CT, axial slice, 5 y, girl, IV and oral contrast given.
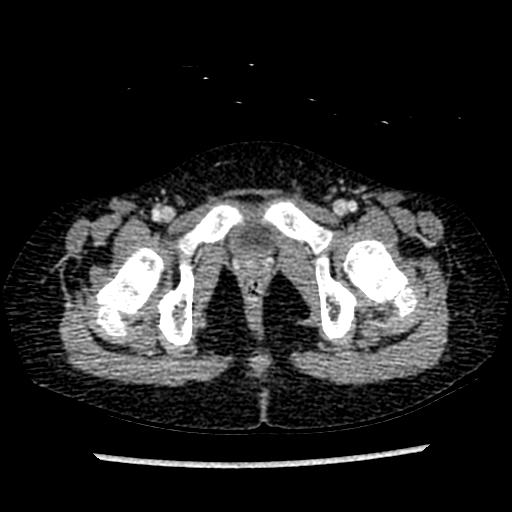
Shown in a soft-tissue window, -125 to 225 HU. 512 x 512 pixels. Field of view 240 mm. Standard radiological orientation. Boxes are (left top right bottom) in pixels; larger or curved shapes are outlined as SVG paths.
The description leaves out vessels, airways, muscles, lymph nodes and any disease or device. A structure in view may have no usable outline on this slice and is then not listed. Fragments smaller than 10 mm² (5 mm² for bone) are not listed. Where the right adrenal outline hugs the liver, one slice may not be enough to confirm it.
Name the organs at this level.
Upper right femur, bladder, rectum and upper left femur.
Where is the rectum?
At (244 278 260 321); area 1.3 cm².
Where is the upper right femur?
Outline M140 252L156 257L161 265V270L145 300L126 314L122 333L115 335L109 329L97 323L100 307L98 295L129 259Z; area 6.4 cm².
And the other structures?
Bladder: (234 223 273 248); area 1.8 cm²
Upper left femur: outline M366 241L381 245L392 263L407 280L414 295L413 309L408 315H402L393 304L381 303L369 297L347 274L344 263L348 253L356 244Z; area 6.7 cm²
Remaining bones: (144 248 155 255); (158 263 194 345); outline M220 205H226L235 208L241 216L240 219L233 223L221 238L212 242H206L202 240L196 244L191 253H185L183 249L178 245V241L194 230L207 214L215 207Z; outline M280 202H289L313 223L330 232L331 236L328 244L316 253L307 241L296 239L287 235L272 221L266 219L265 215L268 209L274 204Z; outline M324 256L327 259L329 276L334 281L341 284L355 299L353 318L350 322L351 325L341 337L329 338L321 324L320 297L315 264L319 258Z
Body surface (skin): outline M255 140L300 146L385 184L441 196L461 209L484 238L510 285L509 302L495 343L484 362L448 389L414 407L374 421L323 430L259 428L220 433L173 427L104 411L40 385L22 358L1 299V285L6 275L39 224L57 208L73 200L122 192L208 149Z